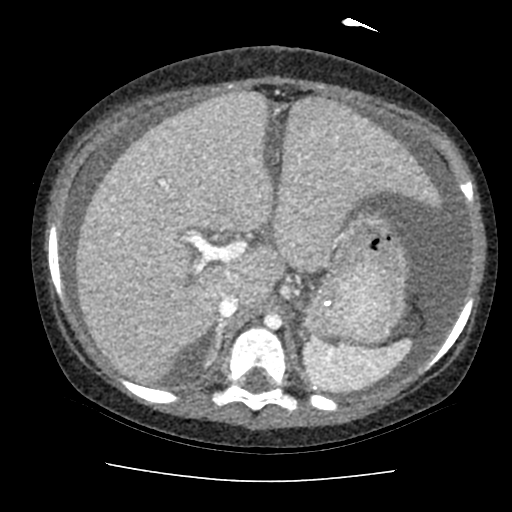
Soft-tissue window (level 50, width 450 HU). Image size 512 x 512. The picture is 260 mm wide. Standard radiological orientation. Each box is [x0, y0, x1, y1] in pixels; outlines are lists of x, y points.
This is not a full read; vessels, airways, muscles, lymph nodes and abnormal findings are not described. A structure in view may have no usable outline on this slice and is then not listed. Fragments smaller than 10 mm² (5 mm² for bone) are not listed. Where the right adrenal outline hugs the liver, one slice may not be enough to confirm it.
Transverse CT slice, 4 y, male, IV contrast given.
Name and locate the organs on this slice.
| Label | Position |
|---|---|
| Liver | outline 233,90 257,92 268,104 262,162 272,181 271,210 264,224 251,231 184,228 178,239 190,250 194,264 227,264 260,242 274,249 276,247 272,220 279,189 286,119 292,103 309,95 345,104 395,136 432,182 442,207 433,210 389,191 368,197 349,213 321,270 302,273 288,264 265,300 252,309 245,308 234,293 225,295 219,301 206,332 181,351 158,383 146,387 123,376 103,356 85,325 76,279 80,224 101,179 131,142 169,116; area 144.5 cm² |
| Right adrenal | outline 220,318 225,320 225,324 223,327 219,352 215,360 209,366 206,368 202,368 201,365 210,348 216,325 218,319; area 1.3 cm² |
| Vertebral canal | [246, 371, 265, 390] |
| Stomach | outline 363,209 384,215 395,227 403,244 409,267 409,285 401,320 392,336 382,343 343,342 307,333 301,328 303,314 326,274 352,215; area 26.2 cm² |
| Spleen | outline 408,336 412,339 411,346 401,362 381,379 355,391 330,392 320,389 311,383 303,367 302,346 311,338 377,348 393,344; area 11.0 cm² |
| Bone | outline 53,227 55,228 56,233 61,292 60,293 58,292 52,279 48,257 50,230; outline 125,381 146,388 166,391 173,395 175,399 170,402 151,402 136,395 128,389 123,383; outline 232,385 237,385 240,388 254,395 275,390 278,388 283,396 287,396 294,400 296,406 294,409 290,410 277,403 266,403 258,409 253,409 242,401 231,401 223,403 221,405 216,403 213,399 215,394 222,394; outline 253,328 267,330 274,335 280,343 285,366 280,383 277,383 264,367 258,365 253,365 235,381 229,377 232,372 230,369 230,360 234,345 240,335; [311, 395, 335, 410]; outline 470,300 471,307 469,315 458,336 447,350 433,363 430,364 430,362 436,356 450,334 465,305; [460, 182, 472, 199] |
| Body surface (skin) | outline 249,46 289,46 325,52 371,68 410,88 440,110 462,134 479,163 491,197 497,234 495,286 483,334 465,375 454,391 433,407 352,439 284,449 230,447 183,439 143,427 100,407 76,390 52,351 40,315 32,273 32,220 42,176 66,133 96,103 144,74 194,56 |